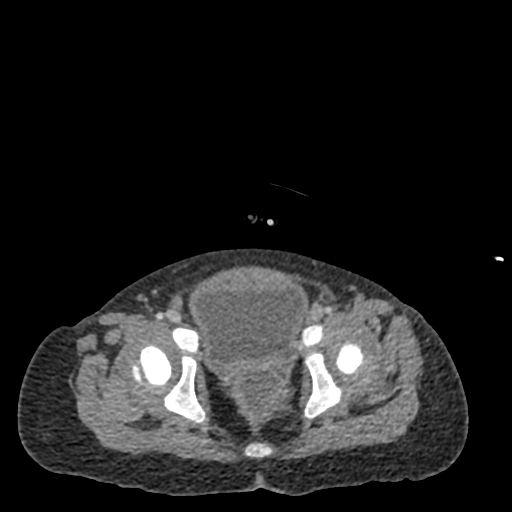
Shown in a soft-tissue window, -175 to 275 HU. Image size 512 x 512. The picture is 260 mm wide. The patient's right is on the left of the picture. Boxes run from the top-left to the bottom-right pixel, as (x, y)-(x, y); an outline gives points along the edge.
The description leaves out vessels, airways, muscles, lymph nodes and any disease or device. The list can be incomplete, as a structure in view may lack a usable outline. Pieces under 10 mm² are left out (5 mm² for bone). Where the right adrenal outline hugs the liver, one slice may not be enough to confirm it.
Axial CT, male, 3 years old, contrast given.
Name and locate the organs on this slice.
Right femoral head: (132, 346)-(171, 385). Urinary bladder at outline (285, 282) (296, 284) (307, 299) (298, 333) (297, 357) (288, 361) (251, 361) (218, 373) (209, 371) (204, 364) (200, 330) (190, 310) (190, 296) (197, 290) (217, 285) (266, 286). Rectum: outline (262, 365) (277, 368) (285, 373) (289, 382) (289, 396) (286, 405) (280, 412) (266, 422) (255, 426) (236, 405) (228, 392) (226, 383) (239, 371). Left femoral head at (337, 344)-(361, 371). The other bones are at outline (184, 356) (188, 356) (195, 361) (193, 390) (197, 402) (204, 412) (204, 417) (201, 421) (196, 421) (174, 411) (171, 411) (164, 404) (165, 397) (179, 382) (182, 376) (182, 358); (172, 328)-(197, 351); (247, 443)-(269, 456); (303, 326)-(322, 345); outline (313, 353) (321, 354) (323, 357) (324, 367) (330, 375) (335, 386) (339, 388) (340, 396) (339, 400) (335, 404) (326, 408) (313, 417) (308, 417) (305, 414) (305, 410) (312, 394) (313, 381) (306, 360). The outer skin contour is at outline (250, 247) (295, 252) (359, 274) (391, 292) (430, 324) (453, 360) (467, 404) (466, 438) (460, 453) (447, 468) (417, 480) (371, 482) (299, 495) (262, 490) (168, 495) (58, 473) (31, 457) (18, 431) (18, 399) (28, 364) (47, 335) (84, 318) (131, 283) (168, 264) (204, 252).